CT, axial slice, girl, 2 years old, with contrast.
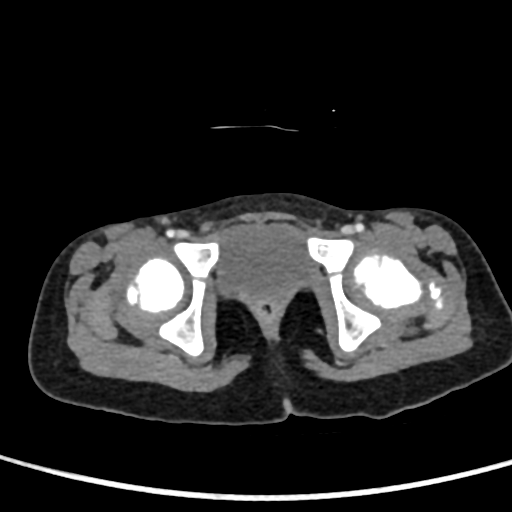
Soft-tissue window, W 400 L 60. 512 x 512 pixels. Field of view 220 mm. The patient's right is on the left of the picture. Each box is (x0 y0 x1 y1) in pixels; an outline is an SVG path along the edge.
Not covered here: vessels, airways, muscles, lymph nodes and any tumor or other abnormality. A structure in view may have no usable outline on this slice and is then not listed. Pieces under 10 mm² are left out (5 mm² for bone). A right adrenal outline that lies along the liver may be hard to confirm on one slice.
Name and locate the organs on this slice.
Urinary bladder at outline M262 224H287L299 232L308 255L306 276L297 286L286 290L223 291L219 281L222 233L237 226Z. Rectum: (258 302 276 318). The right proximal femur is at (126 257 184 313). Left proximal femur at outline M375 253H386L393 256L418 279L423 289V295L419 300L394 308H382L369 303L359 294L354 282V269L364 257Z; (427 280 444 310). Other bones at outline M179 243H215L217 245L216 261L206 276L200 278L205 285L200 311L203 348L197 355L189 354L160 334V327L183 312L192 301L194 277L174 250V247Z; outline M311 238L348 240L353 245L351 254L339 272L343 294L350 303L375 316L379 320V326L351 351L344 350L339 343L338 317L330 284V278L333 274L311 256L308 248V240Z. The skin surface is at outline M267 191L300 194L356 209L422 208L454 221L478 246L501 289L510 299V367L431 403L390 417L296 418L254 427L137 419L71 405L51 397L39 387L28 361L30 329L46 275L68 244L82 234L107 224Z.